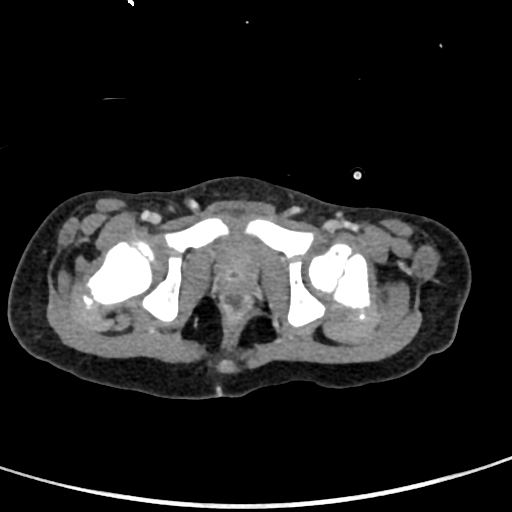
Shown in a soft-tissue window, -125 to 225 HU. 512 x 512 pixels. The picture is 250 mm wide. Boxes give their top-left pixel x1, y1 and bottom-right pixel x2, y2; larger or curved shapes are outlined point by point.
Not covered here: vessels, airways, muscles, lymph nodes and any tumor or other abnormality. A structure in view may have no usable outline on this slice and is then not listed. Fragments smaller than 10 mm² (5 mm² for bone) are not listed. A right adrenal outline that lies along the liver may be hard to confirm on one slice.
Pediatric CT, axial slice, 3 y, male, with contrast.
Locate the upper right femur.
Outline [130, 240, 143, 242, 156, 257, 152, 268, 150, 286, 139, 293, 117, 301, 97, 302, 88, 291, 88, 280, 101, 267, 106, 253, 111, 247].
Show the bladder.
At x1=225 y1=251 x2=248 y2=281.
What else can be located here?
- Rectum: x1=220 y1=289 x2=252 y2=329
- Head of the left femur: outline [337, 243, 351, 247, 365, 260, 368, 307, 349, 307, 327, 292, 318, 289, 310, 279, 309, 267, 312, 260]
- Remaining bones: x1=85 y1=298 x2=90 y2=303; outline [172, 258, 178, 258, 180, 260, 180, 281, 177, 294, 177, 313, 171, 320, 165, 321, 151, 313, 144, 306, 143, 301, 145, 297, 166, 278, 168, 273, 168, 263]; outline [211, 218, 215, 218, 221, 221, 226, 227, 226, 232, 218, 235, 204, 245, 199, 247, 187, 247, 181, 251, 168, 244, 166, 237, 169, 234, 183, 231, 199, 222]; outline [255, 220, 265, 220, 287, 230, 308, 233, 312, 237, 311, 242, 303, 253, 288, 256, 282, 251, 271, 247, 258, 236, 250, 233, 247, 230, 248, 225]; outline [295, 262, 299, 263, 300, 265, 299, 271, 304, 287, 323, 307, 323, 313, 319, 317, 302, 325, 293, 325, 288, 319, 291, 297, 290, 266]
- Body surface (skin): outline [228, 176, 247, 176, 281, 184, 321, 200, 350, 207, 367, 206, 419, 214, 446, 226, 465, 247, 471, 266, 469, 294, 451, 342, 412, 371, 387, 381, 356, 387, 292, 382, 217, 399, 167, 399, 87, 381, 35, 357, 18, 342, 6, 313, 12, 278, 32, 235, 59, 204, 94, 190, 128, 193, 172, 191]